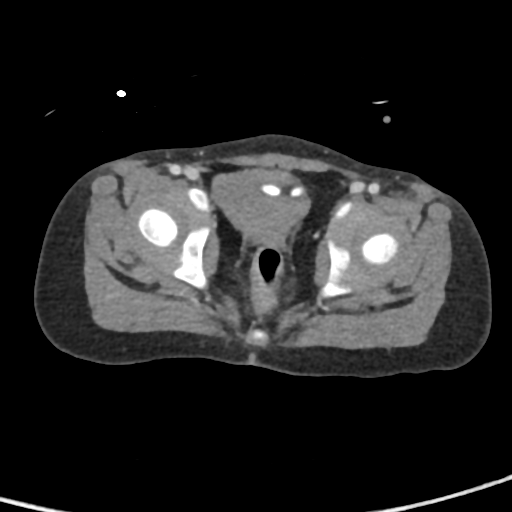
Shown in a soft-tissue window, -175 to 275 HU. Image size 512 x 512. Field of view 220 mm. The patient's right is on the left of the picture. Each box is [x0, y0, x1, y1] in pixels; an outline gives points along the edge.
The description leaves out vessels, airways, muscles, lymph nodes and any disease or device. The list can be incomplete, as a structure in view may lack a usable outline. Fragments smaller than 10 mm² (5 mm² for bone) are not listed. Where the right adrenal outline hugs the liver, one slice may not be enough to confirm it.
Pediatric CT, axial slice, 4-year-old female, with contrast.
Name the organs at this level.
Large intestine, urinary bladder, rectum, uterus and cervix, right femoral head and left femoral head.
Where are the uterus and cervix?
At [262, 236, 285, 251].
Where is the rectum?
At [249, 245, 283, 321]; about 4.0 cm² on this slice.
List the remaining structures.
- Large intestine: [260, 184, 281, 194]; [290, 186, 305, 197]
- Urinary bladder: outline 249,169 277,170 296,176 300,180 300,183 294,186 265,182 257,187 269,196 309,198 309,207 288,232 273,236 247,235 233,224 214,200 211,188 215,175; about 8.7 cm² on this slice
- Right femoral head: [139, 209, 176, 246]; about 2.0 cm² on this slice
- Left femoral head: [363, 233, 395, 263]; about 1.5 cm² on this slice
- Other bones: outline 202,228 207,228 208,233 201,250 201,268 205,282 202,286 199,287 177,277 174,272 182,264 180,259 183,251 183,245 189,234; [189, 189, 207, 209]; outline 330,242 336,248 344,250 348,254 349,259 347,264 343,269 339,271 340,274 335,282 339,287 348,290 343,293 337,293 334,295 325,295 324,288 330,280
- Outer skin contour: outline 264,134 302,138 369,164 407,172 448,194 463,207 483,244 491,280 489,331 481,348 468,361 439,371 383,377 308,377 194,358 159,359 125,365 98,363 63,351 46,336 34,305 36,270 52,215 77,180 97,166 137,152 180,149